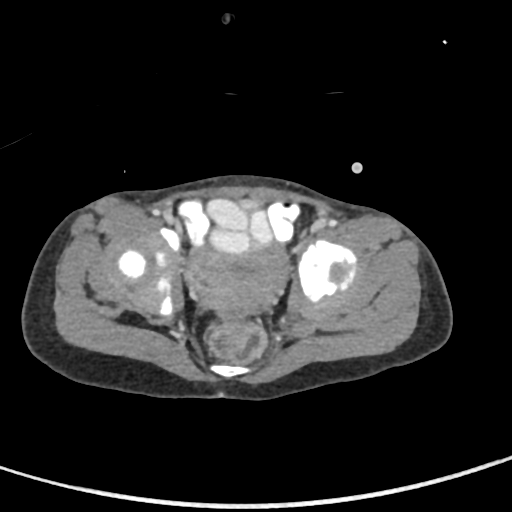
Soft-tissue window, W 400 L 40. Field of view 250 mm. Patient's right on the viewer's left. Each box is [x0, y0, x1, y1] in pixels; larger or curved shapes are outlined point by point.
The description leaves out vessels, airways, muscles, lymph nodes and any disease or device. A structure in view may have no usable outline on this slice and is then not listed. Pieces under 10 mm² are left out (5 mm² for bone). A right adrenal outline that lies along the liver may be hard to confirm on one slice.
Axial CT image, 3-year-old boy, contrast given.
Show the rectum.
Outline 231,320 248,320 259,325 265,331 267,344 262,354 255,361 244,365 227,363 216,358 210,351 208,346 208,334 210,331 217,325; about 5.2 cm² on this slice.
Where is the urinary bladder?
At [189, 265, 215, 291].
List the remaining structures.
- Right femoral head: outline 128,249 140,253 145,260 145,266 139,277 136,279 126,276 117,265 118,258; about 1.5 cm² on this slice
- Small intestine: outline 195,197 208,200 214,197 253,198 264,202 291,200 298,203 301,212 293,223 293,235 288,243 276,240 239,253 229,253 204,245 194,245 188,239 178,208 180,201; about 13.1 cm² on this slice
- Large intestine: outline 275,242 279,242 285,250 289,274 281,292 265,309 253,315 237,316 219,313 201,304 192,286 210,293 217,284 196,263 188,263 188,256 195,247 206,247 226,254 242,254; about 12.7 cm² on this slice
- Other bones: [158, 280, 167, 288]; [161, 229, 178, 248]; [161, 299, 171, 313]; [214, 366, 246, 376]; outline 321,240 347,249 352,253 355,259 351,263 344,260 333,262 329,267 328,279 336,286 335,290 330,294 323,295 317,300 313,300 304,292 300,280 299,266 303,255 309,247
- Outer skin contour: outline 228,174 289,180 333,198 384,212 404,224 424,243 439,267 451,304 451,328 447,338 420,359 362,379 272,399 253,400 152,397 95,387 61,375 30,350 22,331 22,305 28,281 44,243 69,214 116,192 159,189